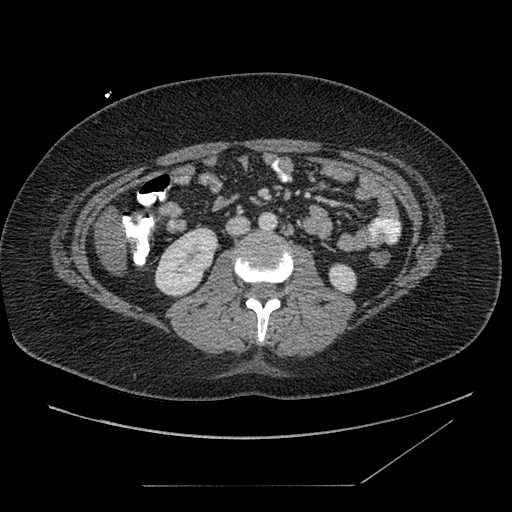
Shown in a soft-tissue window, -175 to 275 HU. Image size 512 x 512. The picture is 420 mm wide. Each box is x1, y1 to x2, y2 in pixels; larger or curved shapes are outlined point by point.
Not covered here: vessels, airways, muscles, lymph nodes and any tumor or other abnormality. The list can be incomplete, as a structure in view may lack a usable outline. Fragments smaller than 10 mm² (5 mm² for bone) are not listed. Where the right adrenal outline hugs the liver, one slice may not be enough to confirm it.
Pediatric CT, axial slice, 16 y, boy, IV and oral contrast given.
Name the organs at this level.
Liver, large intestine, small intestine, right kidney, spinal canal and left kidney.
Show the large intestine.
At x1=123 y1=207 x2=161 y2=267; x1=368 y1=248 x2=389 y2=267.
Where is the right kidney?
Outline [199, 227, 209, 228, 217, 236, 211, 263, 204, 271, 201, 281, 190, 292, 181, 296, 168, 295, 158, 288, 155, 280, 156, 270, 162, 254, 167, 247, 181, 236].
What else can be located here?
- Liver: x1=94 y1=203 x2=126 y2=276
- Small intestine: outline [186, 163, 189, 163, 195, 171, 213, 174, 219, 181, 220, 190, 215, 194, 208, 193, 197, 181, 173, 185, 169, 189, 169, 192, 183, 211, 187, 222, 187, 226, 183, 231, 173, 232, 167, 225, 157, 204, 155, 202, 140, 202, 137, 199, 137, 193, 140, 186, 153, 175, 158, 172, 172, 170]; x1=262 y1=153 x2=294 y2=183; outline [326, 164, 347, 166, 367, 172, 388, 189, 395, 199, 400, 224, 395, 243, 381, 244, 370, 249, 341, 249, 304, 233, 307, 210, 312, 204, 323, 207, 344, 236, 365, 230, 378, 208, 373, 202, 356, 199, 354, 190, 358, 188, 358, 184, 354, 180, 327, 176, 323, 170]
- Spinal canal: x1=252 y1=282 x2=270 y2=299
- Left kidney: x1=329 y1=264 x2=356 y2=293
- Skeleton: outline [286, 254, 291, 258, 293, 268, 289, 275, 281, 281, 246, 281, 235, 270, 236, 263, 238, 261, 241, 261, 246, 262, 251, 268, 255, 270, 261, 272, 271, 271, 279, 265, 284, 255]; outline [251, 298, 262, 305, 264, 305, 272, 299, 276, 299, 279, 302, 278, 307, 274, 309, 269, 315, 265, 335, 261, 340, 258, 337, 258, 317, 256, 313, 246, 304, 247, 301]
- Outer skin contour: outline [249, 72, 303, 74, 356, 88, 417, 120, 458, 155, 485, 196, 501, 252, 499, 293, 481, 332, 451, 358, 398, 381, 358, 393, 306, 401, 286, 401, 263, 395, 242, 395, 208, 403, 160, 401, 97, 385, 28, 355, 14, 338, 2, 295, 0, 239, 1, 228, 18, 192, 43, 156, 71, 128, 112, 100, 172, 82]